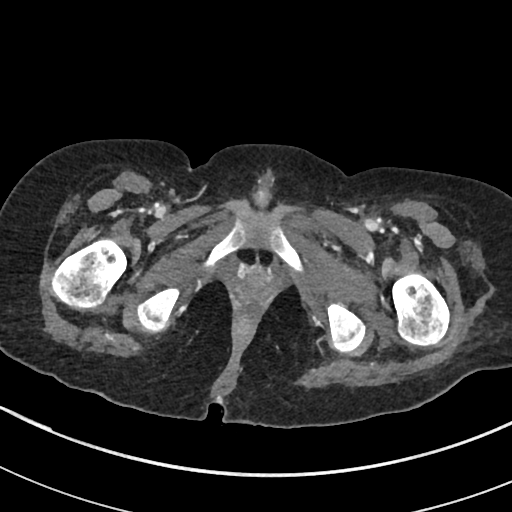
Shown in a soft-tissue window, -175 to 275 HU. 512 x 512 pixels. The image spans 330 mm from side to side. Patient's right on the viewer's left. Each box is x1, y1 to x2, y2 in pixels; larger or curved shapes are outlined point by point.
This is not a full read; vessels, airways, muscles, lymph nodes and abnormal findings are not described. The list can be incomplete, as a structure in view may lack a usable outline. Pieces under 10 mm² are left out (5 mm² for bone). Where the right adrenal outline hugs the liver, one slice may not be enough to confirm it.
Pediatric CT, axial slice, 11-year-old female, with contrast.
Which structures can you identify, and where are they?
- Right proximal femur: outline [101, 240, 111, 241, 120, 248, 126, 258, 125, 269, 100, 304, 73, 306, 66, 303, 54, 290, 52, 285, 54, 275, 67, 257]
- Rectum: outline [242, 314, 246, 314, 251, 318, 250, 330, 247, 337, 244, 340, 239, 339, 235, 327, 237, 319]
- Left proximal femur: outline [412, 275, 421, 276, 428, 280, 441, 295, 448, 309, 449, 321, 445, 333, 439, 340, 429, 345, 412, 343, 403, 338, 397, 330, 398, 315, 392, 296, 392, 287, 397, 280]
- Other bones: outline [167, 289, 176, 289, 178, 292, 177, 298, 163, 327, 157, 330, 149, 329, 140, 321, 138, 315, 138, 307, 151, 297]; outline [234, 226, 241, 227, 245, 230, 243, 242, 235, 249, 216, 260, 213, 264, 207, 265, 206, 262, 212, 250, 228, 235, 229, 232, 234, 228]; outline [277, 230, 282, 231, 284, 237, 297, 254, 301, 268, 300, 269, 296, 269, 290, 265, 273, 247, 272, 241, 274, 239, 274, 233]; outline [332, 304, 340, 305, 351, 312, 359, 319, 365, 327, 364, 335, 361, 341, 356, 347, 351, 350, 341, 351, 334, 345, 328, 317, 328, 308]
- Outer skin contour: outline [113, 138, 166, 142, 197, 163, 230, 146, 281, 144, 306, 150, 349, 173, 378, 167, 412, 168, 472, 178, 510, 194, 510, 368, 474, 373, 436, 399, 409, 411, 341, 425, 278, 429, 231, 425, 214, 412, 194, 421, 151, 415, 73, 389, 21, 366, 0, 350, 1, 202, 20, 179, 50, 153, 79, 142]